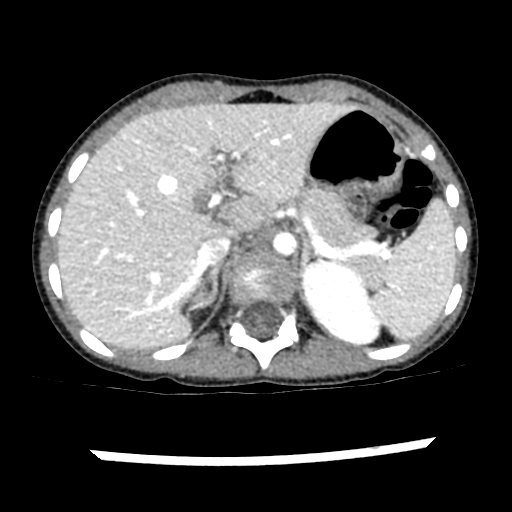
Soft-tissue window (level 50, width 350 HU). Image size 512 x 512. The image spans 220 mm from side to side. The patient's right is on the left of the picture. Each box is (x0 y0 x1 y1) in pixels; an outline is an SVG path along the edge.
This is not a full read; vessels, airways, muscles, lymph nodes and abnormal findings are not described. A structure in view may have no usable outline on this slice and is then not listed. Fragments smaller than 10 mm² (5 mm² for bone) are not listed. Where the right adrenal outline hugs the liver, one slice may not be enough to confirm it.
Axial CT image, 3 y, female, contrast-enhanced.
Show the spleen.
Outline M435 197L443 201L451 216L455 247L453 283L435 319L419 334L403 339L385 326L369 301L384 288L394 250L414 232Z.
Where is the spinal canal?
At (243 302 280 337).
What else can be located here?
- Liver: outline M314 102L351 107L333 117L313 140L307 153L303 180L294 197L271 211L257 230L232 237H208L200 244L193 274L201 280L181 307L191 324V331L185 339L159 347H122L100 339L78 320L66 298L59 271L60 225L80 174L116 133L142 116L171 108Z
- Stomach: outline M353 108H363L375 115L399 145L401 170L395 186L389 191L374 193L360 187L327 189L308 177L307 161L315 141L331 121Z
- Pancreas: outline M310 188H319L337 193L343 202L347 215L355 222L374 228L376 234L366 241L346 248L332 247L324 243L312 226L302 201L304 192Z; (343 253 386 290)
- Small intestine: (342 190 366 221)
- Large intestine: outline M409 157L420 159L430 168L433 173V192L417 221L408 229L397 230L375 221L376 213L373 203L379 196L388 194L395 189L404 163Z
- Right adrenal gland: outline M215 267H217L218 270L217 289L214 299L206 305L191 310H187L194 304L207 298L210 294L213 287V281L209 279L203 283L211 270Z
- Left adrenal gland: (299 239 317 277)
- Right kidney: (194 288 208 301)
- Left kidney: outline M320 260L345 266L359 279L367 294V303L380 323L378 333L372 341L357 343L343 339L332 333L312 313L302 281L306 267Z
- Bones: (48 208 61 236); (48 264 61 297); (68 153 88 182); (80 330 112 356); (153 344 186 360); outline M289 315H293L297 340L293 341L290 345L279 349L271 357L265 368L261 366L259 360L249 349L237 346L231 341L232 337L230 335V329L235 323L240 324L245 333L251 338L262 343L270 341L278 336L280 326Z; (244 270 260 287); (369 344 409 360); (421 145 434 159); (445 284 461 314); (446 184 458 206); (455 227 466 251)
- Skin surface: outline M185 73L246 78L327 73L352 76L401 101L435 132L467 184L478 236L477 272L471 299L459 326L444 344L408 368L323 389L279 385L189 387L135 380L94 365L68 344L42 304L33 272V230L45 188L70 146L106 109L146 84Z